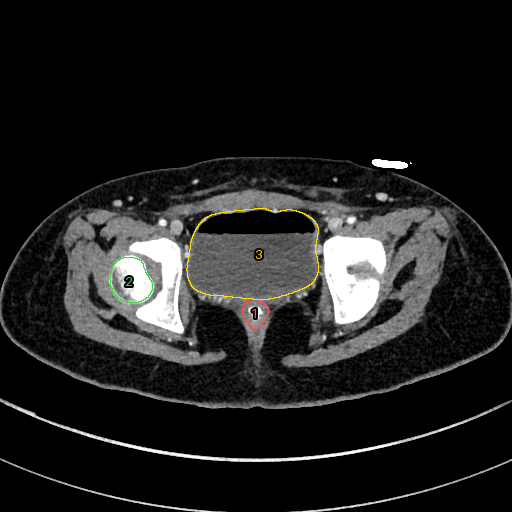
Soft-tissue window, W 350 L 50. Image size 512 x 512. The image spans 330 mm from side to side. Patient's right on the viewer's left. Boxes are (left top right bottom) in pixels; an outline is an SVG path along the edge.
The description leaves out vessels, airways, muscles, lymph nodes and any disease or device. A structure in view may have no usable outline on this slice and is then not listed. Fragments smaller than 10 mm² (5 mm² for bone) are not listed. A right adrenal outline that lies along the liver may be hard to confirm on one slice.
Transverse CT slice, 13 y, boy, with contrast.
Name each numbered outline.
1: rectum
2: head of the right femur
3: bladder
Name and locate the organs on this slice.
| Structure | Location |
|---|---|
| Bladder | outline M254 208L296 210L315 221L318 227L315 246L318 272L314 281L302 289L269 299L209 295L194 289L186 268L190 241L198 224L211 214Z |
| Rectum | (242 301 268 328) |
| Head of the right femur | (110 257 153 302) |
| Remaining bones | outline M160 238L170 240L179 248L182 267L177 307L183 327L180 333L147 322L136 315L139 308L151 302L162 290V264L145 254L132 251L130 246L135 242H145Z; outline M335 236L377 240L381 243L385 255V265L381 273L367 260L351 263L345 267L346 272L357 281L371 278L379 284L377 297L369 310L359 319L346 323H339L335 319L334 304L324 271L323 247L327 240Z |
| Body surface (skin) | outline M236 156H303L349 161L414 179L440 193L481 227L510 267V333L494 349L465 365L386 393L296 409H205L89 385L36 360L1 331V278L27 238L60 206L99 184L123 176Z |